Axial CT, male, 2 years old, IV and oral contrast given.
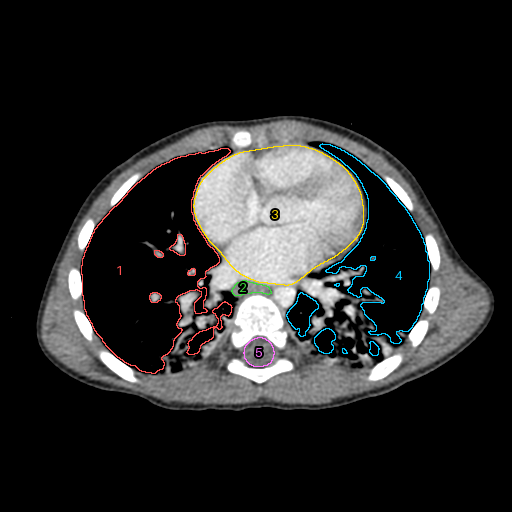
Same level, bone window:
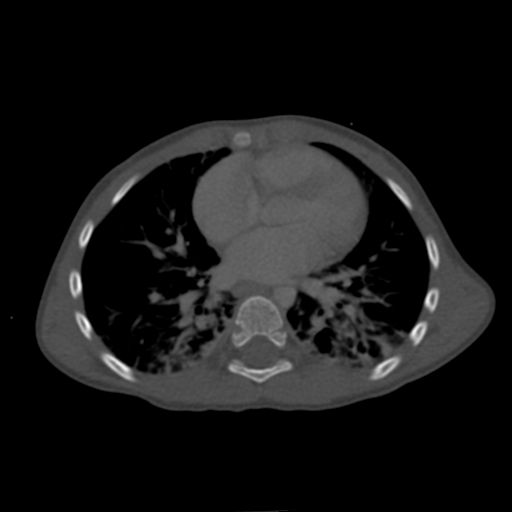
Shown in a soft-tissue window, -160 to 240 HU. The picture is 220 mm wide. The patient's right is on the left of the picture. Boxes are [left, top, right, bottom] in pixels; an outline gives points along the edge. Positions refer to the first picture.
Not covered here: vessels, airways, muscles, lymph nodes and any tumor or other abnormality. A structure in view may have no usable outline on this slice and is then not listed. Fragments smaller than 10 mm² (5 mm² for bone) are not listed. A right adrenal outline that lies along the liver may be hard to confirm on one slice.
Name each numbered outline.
1: right lung
2: esophagus
3: heart
4: left lung
5: spinal canal
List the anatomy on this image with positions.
| Label | Position |
|---|---|
| Right lung | outline 220,148 228,148 230,152 200,176 191,200 193,219 219,257 219,262 197,282 200,288 206,288 203,307 207,311 194,311 194,302 201,295 200,291 190,290 179,295 175,301 181,316 176,324 182,330 170,351 161,358 163,368 155,373 141,371 117,357 105,345 86,315 81,274 84,252 97,225 153,169 180,156 with a hole 178,234 185,244 183,255 169,248; outline 224,301 230,304 232,307 231,312 228,316 223,314 220,317 222,327 220,329 216,327 213,329 213,337 203,343 200,346 199,351 197,353 188,354 186,352 189,347 187,343 188,341 199,331 205,330 217,324 218,319 212,312 212,310 |
| Heart | outline 283,145 312,148 338,162 355,181 363,205 363,224 357,237 337,255 288,285 258,282 236,271 208,240 193,207 200,182 219,163 239,152 |
| Esophagus | [231, 280, 271, 295] |
| Spinal canal | [243, 337, 274, 366] |
| Left lung | outline 300,292 309,296 318,304 318,308 309,317 310,325 305,332 305,335 303,336 300,336 298,334 299,329 295,329 288,321 286,316 289,309 296,302 298,294; [314, 328, 335, 353]; outline 322,143 344,150 377,175 405,207 423,238 429,261 427,289 412,327 408,331 396,332 401,339 399,343 391,342 384,333 368,332 374,331 376,326 364,314 360,304 384,301 366,287 360,290 359,297 347,290 355,276 364,274 364,265 356,269 342,266 336,273 325,271 340,262 360,240 368,218 368,199 356,175 321,148 319,145; [369, 341, 379, 355] |
| Bones | [68, 270, 81, 298]; [74, 311, 91, 339]; [78, 220, 93, 248]; [100, 352, 135, 381]; outline 135,175 137,176 135,181 124,194 115,203 112,204 111,199 114,194 125,182; outline 234,360 239,361 247,368 253,369 263,369 271,367 279,360 288,361 292,365 292,367 291,369 277,373 264,381 257,382 238,373 230,371 228,369 228,366; [232, 295, 286, 347]; [234, 132, 250, 145]; [369, 355, 401, 380]; outline 386,178 390,178 393,180 406,193 412,205 411,209 408,208 394,192; [409, 320, 427, 346]; [424, 287, 439, 312]; [426, 236, 439, 269] |
| Skin surface | outline 272,116 314,118 351,130 383,148 409,171 453,245 491,294 491,314 478,336 439,367 395,389 321,409 173,409 130,394 94,387 58,368 45,354 38,338 40,301 60,248 80,208 97,184 136,153 185,128 215,121 |